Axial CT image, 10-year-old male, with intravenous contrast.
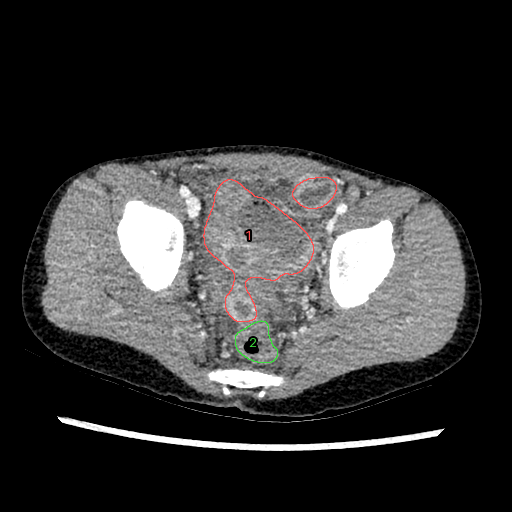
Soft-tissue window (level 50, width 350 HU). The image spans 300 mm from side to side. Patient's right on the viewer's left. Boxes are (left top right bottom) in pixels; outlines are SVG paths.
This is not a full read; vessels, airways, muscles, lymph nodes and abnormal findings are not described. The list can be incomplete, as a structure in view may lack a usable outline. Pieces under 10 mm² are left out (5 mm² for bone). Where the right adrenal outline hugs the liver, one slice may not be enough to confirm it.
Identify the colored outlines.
1: small intestine
2: rectum
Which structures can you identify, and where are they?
- Small intestine: outline M227 179L237 181L255 196L266 199L281 210L307 233L313 244L311 259L301 271L285 273L275 280L251 277L245 282L256 310L255 318L249 321H236L226 311L225 297L232 287L234 274L204 244V227L215 192Z; (292 177 336 208)
- Rectum: (235 320 277 362)
- Bones: outline M133 200L164 210L174 216L182 226L183 248L178 271L171 283L159 290L155 291L145 285L120 249L117 228L123 217L125 205Z; (208 369 282 387); outline M383 220H388L392 224L391 242L394 252L392 265L363 303L342 307L335 300L329 287L332 246L342 234L359 228L372 227Z
- Skin surface: outline M244 144L317 152L410 184L431 195L450 211L469 242L481 291L477 332L468 350L452 367L426 382L354 407L309 417H269L197 405L153 393L65 361L37 338L22 306L24 265L40 217L52 195L66 180L91 166L117 158Z